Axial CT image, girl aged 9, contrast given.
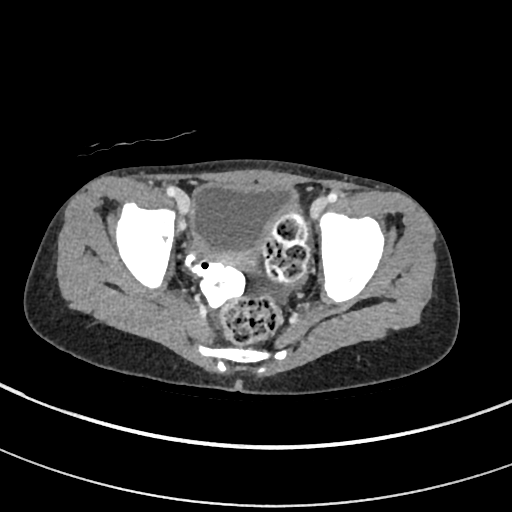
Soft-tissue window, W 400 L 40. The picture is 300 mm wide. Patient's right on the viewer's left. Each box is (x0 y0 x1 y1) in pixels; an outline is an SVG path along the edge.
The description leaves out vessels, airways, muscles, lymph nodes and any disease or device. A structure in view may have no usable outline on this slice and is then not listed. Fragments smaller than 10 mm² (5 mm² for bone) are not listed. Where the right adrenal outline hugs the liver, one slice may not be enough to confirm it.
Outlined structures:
Small intestine: outline M190 253L224 262L240 270L246 277L243 293L241 295L229 297L216 308L210 307L199 285L201 279L192 273L184 264V258Z
Urinary bladder: outline M207 182L243 187L292 186L297 189L298 198L271 221L255 252L244 257H229L206 249L192 235L191 195L195 187Z
Rectum: outline M245 295H268L274 298L280 307L283 322L277 332L264 341L247 345H235L226 340L222 334L219 324V312L229 299Z
Large intestine: outline M293 210L301 212L308 225L310 238L309 266L306 273L299 280L288 284L276 283L266 273L261 247L274 220L280 215Z
Skeleton: outline M127 203H134L146 210L167 209L174 213L173 238L169 257L161 283L157 287H148L138 280L119 253L116 229L123 207Z; outline M200 346L211 349H249L259 352H265L268 355L267 357L257 361H235L224 357L203 355L199 350Z; (218 362 225 371); (275 351 285 359); outline M329 212L342 214L348 218L369 217L377 223L383 236L381 256L372 275L358 293L343 301L331 298L324 286L320 220Z
Outer skin contour: outline M238 158L296 162L369 178L394 186L413 198L438 227L453 265L459 323L448 352L419 373L379 385L304 396H254L178 387L111 372L60 351L33 330L24 310L28 274L50 222L77 190L100 174L118 168Z